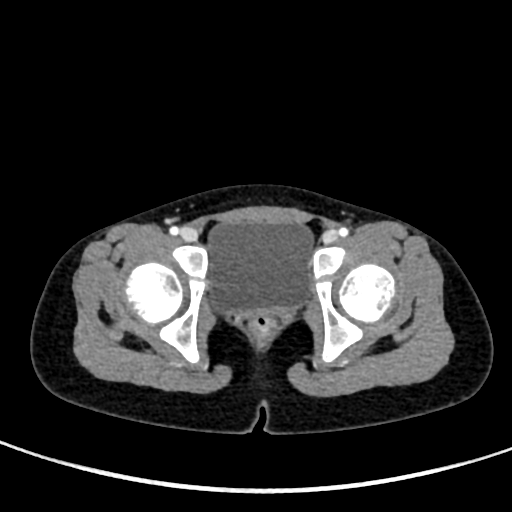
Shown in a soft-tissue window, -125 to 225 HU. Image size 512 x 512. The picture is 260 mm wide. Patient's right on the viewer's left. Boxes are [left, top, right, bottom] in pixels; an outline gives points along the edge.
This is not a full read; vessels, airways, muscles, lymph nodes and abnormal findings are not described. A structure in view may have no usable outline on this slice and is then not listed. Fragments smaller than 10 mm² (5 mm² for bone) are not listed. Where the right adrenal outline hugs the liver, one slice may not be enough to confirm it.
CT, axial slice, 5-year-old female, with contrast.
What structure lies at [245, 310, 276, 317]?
Uterus and cervix.
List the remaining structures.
- Right femoral head: outline 149,263 159,264 171,270 176,276 182,291 181,300 176,310 167,318 156,322 151,322 141,317 131,305 125,291 126,283 131,273 136,268; about 6.6 cm² on this slice
- Urinary bladder: outline 248,221 294,221 311,231 309,292 297,309 263,308 222,313 213,306 209,294 209,233 223,222; about 22.9 cm² on this slice
- Rectum: [248, 317, 276, 347]; about 1.7 cm² on this slice
- Left femoral head: [339, 265, 394, 321]; about 6.2 cm² on this slice
- Other bones: outline 191,280 199,282 202,281 204,283 196,321 195,337 198,359 195,362 189,361 174,346 160,337 160,331 163,327 175,319 180,318 187,311 191,300 189,285; [173, 246, 207, 278]; [313, 247, 344, 278]; outline 326,281 331,283 330,299 333,308 362,332 362,335 358,340 346,347 331,361 325,361 322,356 325,335 324,318 316,289 316,284
- Outer skin contour: outline 240,184 279,184 317,192 393,216 439,242 470,282 491,332 492,362 480,388 457,407 430,417 364,431 307,437 277,437 260,431 225,437 154,429 82,411 52,394 40,381 32,364 30,333 46,281 63,254 90,233 139,212 198,192